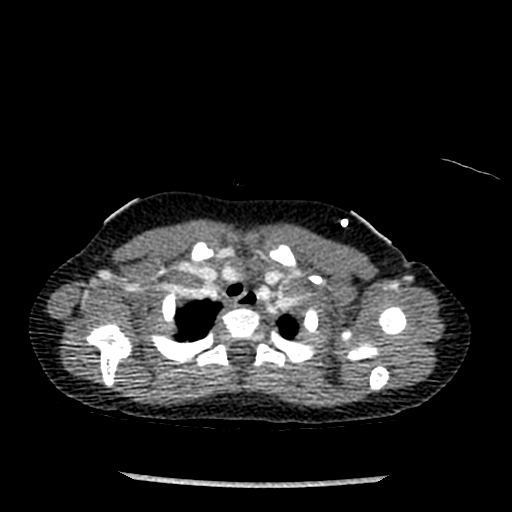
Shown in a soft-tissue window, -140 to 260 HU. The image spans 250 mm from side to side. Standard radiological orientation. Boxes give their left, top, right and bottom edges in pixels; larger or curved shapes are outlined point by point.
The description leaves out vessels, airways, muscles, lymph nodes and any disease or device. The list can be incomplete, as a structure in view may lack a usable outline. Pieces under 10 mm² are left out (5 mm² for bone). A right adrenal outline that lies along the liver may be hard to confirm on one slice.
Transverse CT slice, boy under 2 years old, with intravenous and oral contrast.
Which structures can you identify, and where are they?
Vertebral canal: outline (238, 339) (248, 340) (255, 347) (255, 357) (249, 365) (234, 365) (228, 359) (226, 352) (227, 348) (232, 341)
Right lung: outline (204, 300) (219, 305) (210, 327) (205, 334) (200, 337) (193, 339) (184, 337) (181, 334) (176, 321) (177, 313) (193, 302) (201, 302)
Left lung: left=277, top=314, right=298, bottom=338
Esophagus: outline (248, 288) (253, 289) (258, 296) (258, 301) (254, 306) (232, 308) (227, 305) (228, 299) (238, 297)
Bone: outline (108, 324) (116, 325) (127, 338) (131, 347) (129, 354) (121, 358) (117, 363) (113, 378) (114, 381) (110, 385) (106, 384) (103, 380) (100, 367) (101, 350) (97, 346) (91, 344) (86, 338) (95, 328); outline (210, 334) (212, 335) (213, 340) (210, 346) (194, 354) (190, 359) (182, 362) (166, 357) (154, 344) (155, 343) (152, 338) (153, 336) (163, 336) (178, 343) (192, 343) (202, 340); left=162, top=290, right=175, bottom=321; left=192, top=242, right=213, bottom=261; outline (220, 344) (225, 348) (227, 365) (223, 365) (220, 363) (207, 363) (203, 365) (198, 365) (197, 358) (201, 354) (212, 350); outline (238, 309) (249, 310) (258, 316) (258, 323) (249, 337) (233, 337) (224, 322) (223, 316) (233, 310); outline (260, 344) (265, 344) (274, 351) (281, 353) (285, 357) (283, 365) (280, 366) (272, 361) (263, 361) (259, 365) (255, 365) (257, 348); left=269, top=245, right=295, bottom=266; outline (272, 332) (274, 332) (284, 340) (289, 342) (301, 343) (310, 346) (313, 353) (308, 359) (305, 359) (303, 361) (292, 361) (287, 354) (277, 347) (272, 341); left=304, top=309, right=317, bottom=332; left=342, top=332, right=350, bottom=339; left=347, top=344, right=377, bottom=360; left=370, top=366, right=388, bottom=389; outline (391, 307) (399, 308) (405, 317) (404, 328) (399, 332) (393, 334) (385, 332) (379, 323) (381, 314)
Body surface (skin): outline (170, 191) (227, 198) (315, 200) (357, 214) (404, 254) (432, 271) (461, 302) (469, 319) (470, 339) (459, 368) (436, 394) (416, 407) (386, 417) (338, 423) (151, 419) (96, 409) (65, 395) (46, 375) (32, 346) (30, 314) (39, 292) (54, 271) (80, 250) (117, 209) (137, 198)